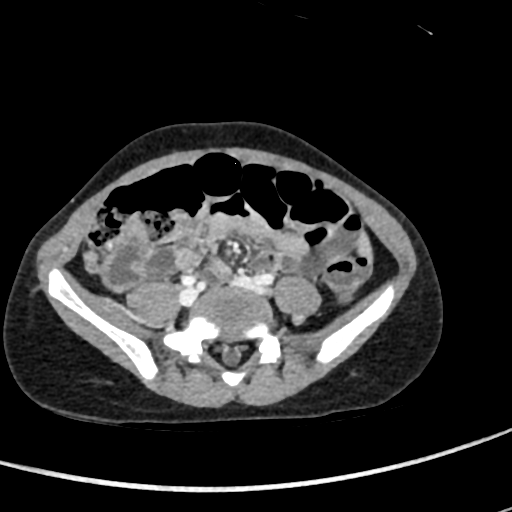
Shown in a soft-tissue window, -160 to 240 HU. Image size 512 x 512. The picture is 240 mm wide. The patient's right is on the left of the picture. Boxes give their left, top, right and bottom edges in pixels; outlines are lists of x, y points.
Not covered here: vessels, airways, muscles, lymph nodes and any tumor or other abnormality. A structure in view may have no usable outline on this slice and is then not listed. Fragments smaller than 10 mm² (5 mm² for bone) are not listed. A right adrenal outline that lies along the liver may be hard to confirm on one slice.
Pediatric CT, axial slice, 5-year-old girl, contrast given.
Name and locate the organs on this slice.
- Large bowel: outline (180, 163) (193, 166) (197, 184) (205, 197) (196, 214) (185, 221) (182, 233) (160, 244) (129, 237) (108, 254) (98, 272) (86, 271) (82, 260) (87, 248) (86, 235) (108, 193) (120, 184); outline (348, 256) (365, 256) (371, 266) (371, 275) (356, 290) (350, 304) (340, 305) (336, 301) (334, 291) (323, 280) (322, 273) (324, 268) (330, 263)
- Small bowel: outline (209, 150) (227, 152) (247, 162) (306, 172) (333, 186) (356, 208) (373, 260) (366, 254) (342, 255) (325, 263) (312, 276) (264, 271) (251, 265) (262, 250) (256, 240) (241, 233) (225, 232) (216, 236) (208, 247) (208, 230) (202, 227) (195, 243) (201, 258) (197, 266) (166, 278) (143, 281) (125, 293) (108, 289) (102, 283) (101, 275) (108, 258) (118, 246) (133, 238) (154, 246) (177, 240) (184, 233) (187, 222) (202, 209) (207, 196) (198, 181) (192, 160) with a hole (286, 223) (297, 223) (302, 231) (285, 233) (282, 228)
- Bone: outline (54, 269) (62, 275) (74, 293) (97, 316) (116, 328) (136, 337) (145, 344) (157, 369) (152, 378) (145, 378) (131, 358) (106, 333) (50, 294) (48, 291) (49, 274); outline (196, 317) (204, 318) (206, 321) (213, 324) (218, 331) (216, 336) (212, 338) (205, 338) (201, 341) (202, 352) (198, 355) (199, 360) (191, 362) (188, 359) (189, 357) (187, 355) (183, 355) (178, 350) (166, 345) (164, 342) (164, 338) (168, 334) (184, 331) (189, 326) (191, 320); left=222, top=372, right=243, bottom=385; outline (259, 324) (263, 324) (267, 328) (267, 333) (271, 336) (274, 336) (279, 344) (280, 353) (274, 362) (261, 362) (260, 359) (262, 354) (259, 350) (259, 345) (263, 339) (259, 336) (249, 337) (246, 334) (249, 330); outline (390, 286) (393, 290) (393, 297) (384, 313) (358, 333) (338, 355) (327, 362) (320, 361) (317, 357) (323, 342) (361, 314)
- Body surface (skin): outline (230, 121) (267, 124) (303, 139) (376, 190) (413, 224) (433, 263) (442, 302) (441, 334) (427, 365) (407, 387) (381, 404) (304, 419) (107, 425) (64, 417) (37, 405) (20, 388) (1, 354) (1, 312) (34, 235) (116, 152) (137, 137) (173, 124)